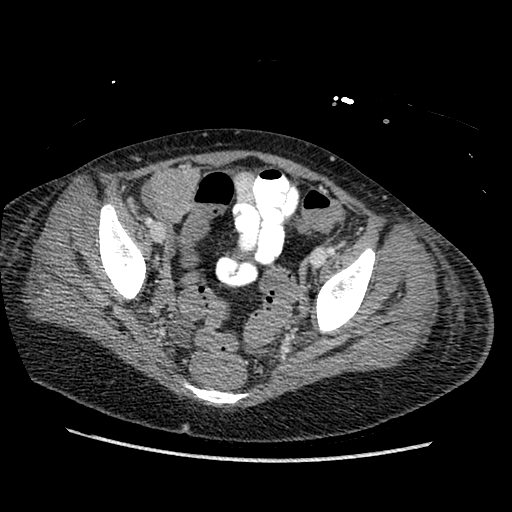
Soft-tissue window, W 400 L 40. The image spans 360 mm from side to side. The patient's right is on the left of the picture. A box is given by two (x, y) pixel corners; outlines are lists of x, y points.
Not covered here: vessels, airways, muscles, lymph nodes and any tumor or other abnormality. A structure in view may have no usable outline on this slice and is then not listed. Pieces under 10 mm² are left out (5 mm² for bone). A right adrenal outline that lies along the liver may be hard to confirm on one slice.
Axial CT image, 12-year-old female, IV and oral contrast given.
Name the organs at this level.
Large bowel, rectum and small bowel.
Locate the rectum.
Outline (204, 328) (231, 332) (237, 337) (237, 353) (246, 367) (245, 379) (239, 386) (225, 389) (210, 388) (198, 384) (192, 378) (191, 362) (196, 352) (194, 337) (198, 330).
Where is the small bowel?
Outline (250, 167) (274, 167) (295, 178) (299, 183) (299, 201) (285, 232) (279, 258) (274, 263) (263, 265) (252, 283) (233, 287) (219, 279) (216, 266) (234, 234) (232, 206) (236, 200) (235, 173) (240, 168).
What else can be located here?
Large bowel: outline (178, 167) (216, 169) (230, 176) (234, 184) (229, 205) (212, 219) (208, 232) (195, 246) (201, 260) (198, 266) (205, 274) (207, 286) (231, 309) (231, 315) (215, 328) (209, 327) (203, 317) (193, 321) (180, 313) (179, 273) (173, 235) (143, 206) (139, 196) (140, 188) (149, 176); outline (278, 265) (281, 265) (294, 276) (298, 286) (297, 298) (281, 329) (265, 346) (250, 349) (242, 342) (243, 329) (251, 312) (258, 308) (264, 300) (264, 294) (259, 284) (264, 270); outline (312, 187) (319, 188) (330, 194) (340, 202) (344, 209) (344, 217) (339, 226) (332, 232) (322, 236) (304, 235) (297, 229) (297, 221) (301, 214) (302, 196) (306, 190)
Bone: outline (108, 204) (114, 209) (121, 226) (144, 259) (146, 268) (144, 279) (138, 292) (132, 298) (124, 297) (114, 287) (104, 270) (101, 260) (99, 245) (100, 212); outline (186, 385) (192, 386) (200, 390) (214, 390) (217, 392) (218, 391) (223, 393) (230, 393) (234, 395) (246, 395) (233, 403) (211, 402) (209, 400) (198, 397); outline (368, 248) (371, 249) (375, 257) (371, 275) (359, 307) (339, 327) (329, 331) (320, 329) (316, 313) (319, 291) (332, 276) (353, 263)
Body surface (skin): outline (210, 128) (261, 130) (317, 145) (383, 187) (461, 251) (479, 272) (493, 311) (491, 346) (477, 372) (439, 399) (379, 427) (310, 443) (263, 446) (208, 443) (150, 431) (83, 407) (40, 386) (22, 359) (1, 294) (0, 239) (4, 210) (25, 192) (113, 150) (169, 134)